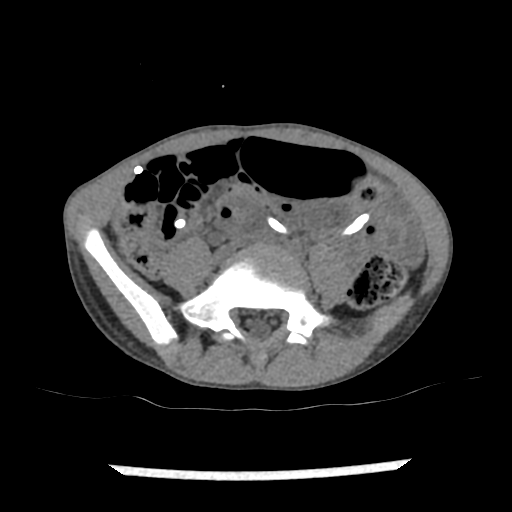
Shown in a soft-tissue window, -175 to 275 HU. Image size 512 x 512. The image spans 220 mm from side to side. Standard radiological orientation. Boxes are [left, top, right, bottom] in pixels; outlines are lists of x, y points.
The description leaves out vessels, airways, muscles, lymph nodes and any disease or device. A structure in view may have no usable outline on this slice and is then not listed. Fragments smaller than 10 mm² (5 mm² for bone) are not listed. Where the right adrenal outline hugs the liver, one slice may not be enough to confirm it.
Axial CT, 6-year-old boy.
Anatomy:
- Large intestine: outline 144,170 158,177 157,226 167,258 167,268 159,279 147,277 122,259 110,228 112,212 122,186; outline 252,134 353,150 387,184 388,194 377,205 361,211 356,211 347,199 298,201 272,195 257,185 240,160 240,147; outline 375,250 387,252 403,265 407,275 406,282 401,291 389,301 375,307 360,309 352,306 347,301 345,288 366,255
- Small intestine: outline 238,135 244,136 238,146 241,169 260,190 274,198 298,203 346,201 355,213 360,213 382,204 390,195 389,182 392,182 408,200 419,224 424,242 420,265 410,268 391,252 374,247 352,269 327,243 317,243 310,251 260,242 233,243 210,220 205,221 199,231 168,249 159,224 160,177 148,169 133,173 133,167 156,156 185,152
- Bones: outline 93,229 98,232 105,248 117,266 157,302 176,335 167,343 158,343 153,339 135,308 87,250 85,246 86,238 88,233; outline 240,263 250,266 260,279 292,291 301,291 310,305 327,319 317,325 309,336 304,337 305,343 287,340 290,334 287,328 289,313 282,308 231,308 228,315 241,337 235,335 229,339 223,336 230,332 228,329 215,331 191,322 181,307 205,291 227,269
- Skin surface: outline 280,124 317,128 383,154 408,170 435,197 449,224 451,261 443,286 425,318 402,345 376,365 339,383 305,391 202,387 167,375 121,351 90,318 72,280 64,239 64,210 71,195 85,182 119,162 182,132 210,126